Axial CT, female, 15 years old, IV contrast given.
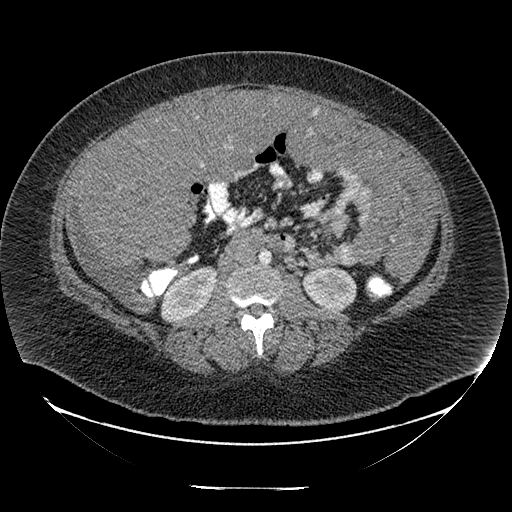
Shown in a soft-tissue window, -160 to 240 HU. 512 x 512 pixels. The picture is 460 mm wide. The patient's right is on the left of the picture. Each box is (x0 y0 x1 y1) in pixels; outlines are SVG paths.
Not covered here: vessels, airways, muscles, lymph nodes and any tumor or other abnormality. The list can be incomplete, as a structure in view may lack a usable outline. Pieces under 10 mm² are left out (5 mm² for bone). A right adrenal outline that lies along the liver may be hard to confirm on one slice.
Structures:
| Structure | Location |
|---|---|
| Spinal canal | (251 303 264 317) |
| Duodenum | (231 229 263 245) |
| Small intestine | outline M281 130L288 131V150L280 160V164L292 180V187L274 189L271 186L274 178L269 172L268 164L233 183L230 186V199L235 204L251 209L259 205L266 210V213L257 221L223 237L221 233L224 224L219 218L207 224L202 221V209L206 200L201 195L194 197L189 190V185L197 180L205 184L206 173H215L219 179H225L230 177L232 171L249 168L253 154L262 149Z; outline M328 161L343 163L370 186L372 210L362 236L363 255L357 263L350 266L330 264L311 267L305 255L297 248L288 252L267 248L262 234L290 231L297 243L309 249L314 244L323 255L331 246L350 241L358 234L360 228L357 224L356 208L353 206L346 209L351 217L341 236L324 234L322 226L307 219L300 210L329 192L328 207L339 194L342 181L333 174H325L317 183L311 184L307 180L313 166Z |
| Large intestine | outline M195 250L200 251L203 254L202 259L195 265L186 267L166 286L157 298L149 299L143 294L141 288V280L143 276L154 269L164 267L185 253Z; (364 272 397 300) |
| Right kidney | (161 267 217 322) |
| Left kidney | (302 267 357 310) |
| Skeleton | outline M254 295H259L265 300L273 301L269 305L260 302H254L245 306H241L232 299V297L234 296L241 300H245Z; outline M265 313H268L272 316L273 326L267 328L264 331L262 336V352L261 354H259L257 351L256 341L252 330H244L240 322L245 314L252 316L255 319H258Z |
| Outer skin contour | outline M234 50L299 52L369 72L420 101L457 140L491 198L509 278L508 300L494 349L485 367L475 377L449 383L386 411L341 423L304 427L203 425L134 413L103 401L22 358L2 296L0 229L13 188L36 147L70 109L118 78L175 58Z |